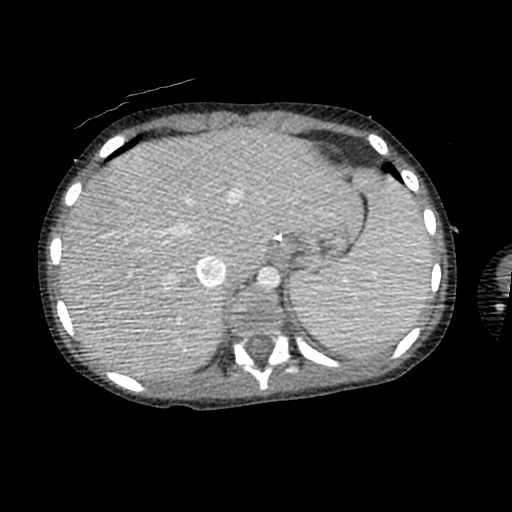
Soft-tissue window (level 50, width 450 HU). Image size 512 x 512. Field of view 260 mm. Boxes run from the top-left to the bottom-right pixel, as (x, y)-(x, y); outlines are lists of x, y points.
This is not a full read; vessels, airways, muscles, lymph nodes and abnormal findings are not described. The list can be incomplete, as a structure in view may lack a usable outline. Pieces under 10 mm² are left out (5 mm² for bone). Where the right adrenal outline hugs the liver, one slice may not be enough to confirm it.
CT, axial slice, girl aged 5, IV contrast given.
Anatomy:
| Label | Position |
|---|---|
| Spinal canal | (246, 333)-(272, 359) |
| Esophagus | (264, 256)-(278, 265) |
| Liver | outline (238, 127) (258, 128) (298, 138) (316, 151) (355, 190) (361, 201) (363, 213) (355, 237) (351, 238) (344, 225) (335, 223) (318, 229) (307, 239) (303, 246) (303, 263) (287, 264) (275, 254) (263, 256) (256, 267) (226, 294) (217, 345) (211, 357) (199, 368) (177, 375) (144, 377) (127, 375) (108, 367) (82, 343) (62, 289) (64, 229) (71, 212) (93, 178) (129, 149) (155, 140); 123.9 cm² |
| Spleen | outline (361, 168) (388, 174) (412, 194) (427, 233) (430, 280) (415, 322) (395, 344) (375, 355) (349, 356) (328, 349) (305, 329) (294, 309) (289, 284) (295, 270) (337, 262) (359, 240) (370, 209) (367, 197) (352, 182) (354, 173); 41.5 cm² |
| Stomach | (309, 227)-(346, 256); 2.3 cm² |
| Bones | (50, 238)-(62, 263); (57, 301)-(73, 334); (65, 183)-(82, 205); (100, 136)-(123, 157); (108, 372)-(142, 391); outline (242, 343) (244, 351) (253, 362) (251, 366) (253, 369) (262, 373) (269, 368) (271, 370) (267, 378) (267, 386) (264, 389) (260, 388) (259, 380) (245, 368) (245, 365) (239, 364) (236, 361) (235, 347); (269, 337)-(288, 364); outline (299, 337) (311, 348) (334, 361) (336, 364) (333, 366) (327, 366) (317, 363) (305, 357) (298, 345) (297, 339); (369, 134)-(387, 153); (393, 328)-(419, 357); (402, 170)-(418, 190); (424, 209)-(435, 234); (431, 264)-(440, 290) |
| Skin surface | outline (178, 102) (309, 102) (338, 106) (376, 121) (411, 153) (433, 183) (445, 209) (453, 233) (457, 263) (457, 293) (451, 318) (441, 340) (422, 361) (390, 381) (368, 387) (226, 409) (190, 409) (153, 407) (125, 399) (87, 379) (66, 360) (48, 327) (38, 283) (38, 242) (54, 193) (74, 161) (109, 124) (138, 110); (478, 246)-(510, 325) |